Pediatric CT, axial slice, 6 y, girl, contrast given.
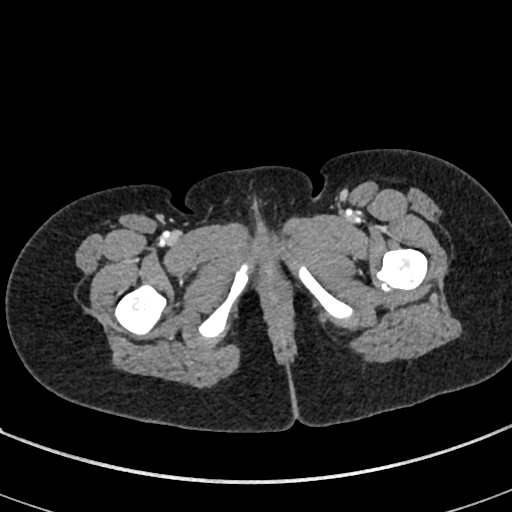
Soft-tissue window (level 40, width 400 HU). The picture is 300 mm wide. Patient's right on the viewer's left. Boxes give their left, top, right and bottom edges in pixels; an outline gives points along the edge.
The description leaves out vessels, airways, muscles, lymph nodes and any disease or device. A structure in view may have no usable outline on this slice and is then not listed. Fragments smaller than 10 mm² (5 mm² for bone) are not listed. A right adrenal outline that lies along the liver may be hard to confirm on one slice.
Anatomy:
[{"structure": "right proximal femur", "location": ["outline (145, 285) (150, 285) (165, 298) (166, 303) (158, 320) (150, 330) (143, 334) (137, 334) (126, 329) (118, 321) (114, 311) (120, 300) (126, 294)"], "area": "about 6.1 cm² on this slice"},
{"structure": "left proximal femur", "location": ["outline (397, 249) (414, 249) (421, 252) (427, 260) (426, 272) (421, 282) (414, 288) (401, 289) (392, 287) (390, 290) (385, 291) (381, 287) (383, 281) (379, 279) (376, 274) (382, 268) (385, 253) (390, 250)"], "area": "about 5.9 cm² on this slice"},
{"structure": "other bones", "location": ["outline (243, 265) (247, 267) (245, 271) (247, 280) (229, 308) (224, 328) (217, 335) (212, 337) (203, 335) (199, 330) (200, 326) (227, 299) (234, 282) (236, 273) (240, 270)", "outline (302, 267) (304, 267) (321, 287) (332, 297) (348, 306) (351, 309) (351, 313) (348, 316) (341, 318) (332, 315) (302, 281) (299, 274) (300, 269)"]},
{"structure": "outer skin contour", "location": ["outline (378, 148) (423, 152) (457, 166) (483, 186) (510, 215) (511, 362) (510, 366) (487, 380) (413, 407) (360, 421) (326, 427) (297, 425) (268, 435) (224, 435) (133, 421) (70, 403) (46, 389) (17, 354) (3, 309) (8, 278) (27, 241) (67, 204) (94, 192) (133, 184) (159, 186) (179, 198) (208, 176) (256, 166) (286, 166) (316, 176) (331, 159) (341, 154)"]}]